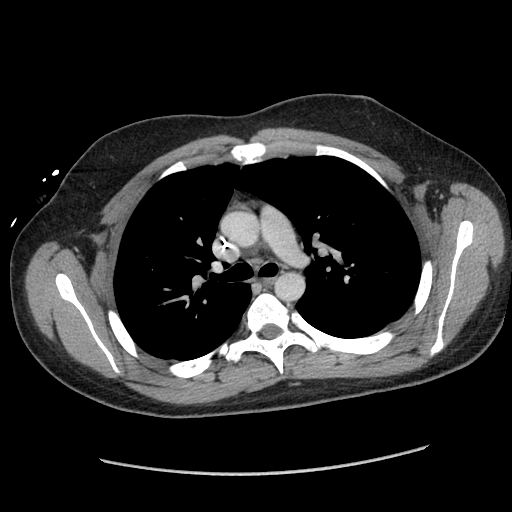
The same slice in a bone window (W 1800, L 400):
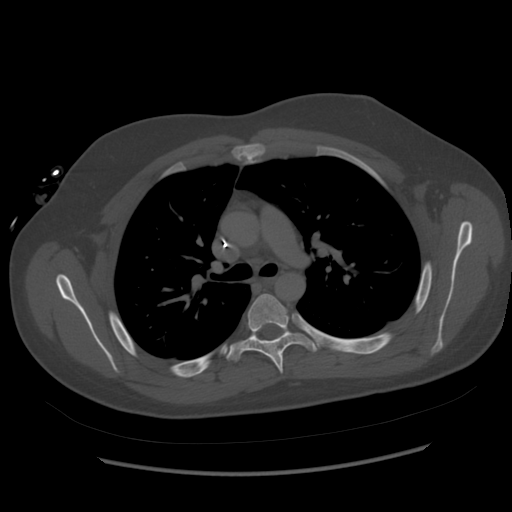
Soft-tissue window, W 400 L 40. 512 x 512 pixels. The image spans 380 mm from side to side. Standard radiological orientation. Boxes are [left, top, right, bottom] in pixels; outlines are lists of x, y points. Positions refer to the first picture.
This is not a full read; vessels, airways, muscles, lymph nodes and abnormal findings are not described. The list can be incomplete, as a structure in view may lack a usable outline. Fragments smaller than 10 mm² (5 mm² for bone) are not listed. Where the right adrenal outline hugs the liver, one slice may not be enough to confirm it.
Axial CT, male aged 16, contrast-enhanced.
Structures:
Right lung: outline 222,164 238,166 238,171 211,242 214,258 204,275 195,273 191,277 188,293 158,305 184,302 186,310 191,297 202,285 213,281 212,273 222,274 236,264 247,264 251,269 251,275 241,280 251,291 249,302 231,334 210,351 192,359 157,357 134,340 116,304 114,273 124,231 142,199 163,178 with a hole 199,235 204,242 202,246 195,242 with a hole 184,255 191,255 202,262 187,260 with a hole 163,287 171,287 172,290 163,292
Left lung: outline 311,156 340,158 367,173 399,205 417,240 419,280 411,302 399,317 368,335 331,335 309,323 296,308 306,291 305,270 317,257 331,257 354,276 356,264 353,261 347,264 342,251 323,241 318,231 311,235 309,241 312,250 306,251 302,235 281,209 251,191 236,188 239,174 245,166 with a hole 345,273 352,276 348,284 342,279
Esophagus: [261, 278, 273, 289]
Spinal canal: [263, 324, 279, 338]
Skeleton: outline 58,274 63,274 68,277 77,300 85,310 92,323 96,335 111,354 115,366 118,370 117,371 114,370 107,356 95,340 81,312 74,304 68,300 65,300 60,295 55,283 55,279; outline 111,312 118,317 130,337 133,343 135,355 132,355 123,347 113,332 109,320 109,314; [162, 162, 185, 176]; outline 208,354 210,355 208,358 208,366 199,374 189,377 182,377 175,374 171,369 172,366 175,364 189,360 194,360; outline 262,294 273,296 286,309 288,320 285,328 292,334 299,333 312,341 314,339 292,320 292,314 298,314 310,326 329,336 357,339 387,333 390,335 389,341 369,354 333,350 328,344 321,345 312,351 301,344 292,343 282,352 281,372 268,356 256,350 244,350 237,360 228,359 220,351 222,347 225,345 228,350 231,344 245,340 254,333 248,326 248,311 with a hole 266,322 274,323 285,331 272,340 260,340 254,332; [232, 143, 265, 163]; outline 317,146 335,148 361,160 377,173 383,183 380,182 365,169 348,159 329,153 317,154; outline 428,262 431,266 431,285 425,303 422,308 418,312 416,312 415,298 420,285 422,271 424,266; outline 463,221 470,222 473,227 472,241 462,250 456,264 453,291 449,303 445,309 441,327 441,340 443,345 439,350 432,353 431,349 437,339 439,319 446,304 445,302 450,288 451,268 456,251 457,234 459,226
Outer skin contour: outline 311,94 353,94 372,98 463,151 495,180 510,219 511,272 510,292 501,325 489,346 468,365 417,385 303,407 211,417 176,419 123,411 74,391 50,374 30,352 16,325 10,293 10,260 19,233 42,201 55,190 62,174 99,138 134,122 178,114 237,116